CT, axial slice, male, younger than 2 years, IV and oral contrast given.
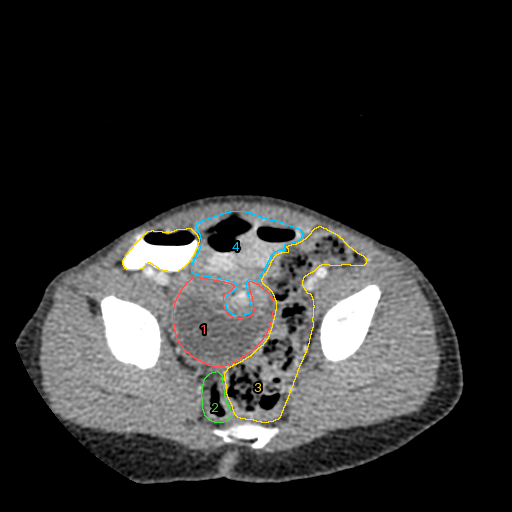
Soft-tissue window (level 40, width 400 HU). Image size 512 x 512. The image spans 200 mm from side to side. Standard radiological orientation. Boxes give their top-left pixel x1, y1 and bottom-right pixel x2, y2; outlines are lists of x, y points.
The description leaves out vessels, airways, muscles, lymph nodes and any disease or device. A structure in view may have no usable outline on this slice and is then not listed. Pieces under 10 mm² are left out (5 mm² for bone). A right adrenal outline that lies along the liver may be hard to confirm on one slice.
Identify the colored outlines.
1: urinary bladder
2: rectum
3: large intestine
4: small intestine
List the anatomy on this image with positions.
- Small intestine: outline [230, 211, 250, 212, 302, 231, 299, 240, 286, 243, 284, 250, 278, 250, 270, 257, 257, 281, 249, 279, 246, 282, 251, 311, 244, 315, 234, 315, 226, 308, 225, 297, 237, 287, 234, 282, 191, 271, 201, 244, 196, 224]
- Large intestine: outline [186, 228, 191, 228, 197, 234, 199, 242, 189, 262, 178, 271, 162, 270, 149, 262, 139, 269, 124, 268, 122, 264, 123, 258, 147, 231, 170, 232]; outline [318, 226, 337, 234, 363, 255, 366, 263, 322, 264, 303, 278, 302, 284, 313, 299, 313, 327, 281, 415, 268, 422, 237, 417, 226, 394, 224, 372, 249, 356, 269, 335, 276, 301, 261, 279, 276, 254, 287, 252, 286, 246, 301, 241]
- Urinary bladder: outline [193, 277, 233, 284, 234, 287, 223, 297, 225, 310, 233, 317, 247, 317, 253, 313, 249, 281, 261, 286, 272, 298, 273, 312, 265, 336, 251, 351, 232, 363, 208, 365, 186, 352, 177, 340, 173, 324, 174, 302, 182, 287]
- Rectum: outline [215, 371, 218, 371, 222, 375, 224, 396, 231, 411, 230, 417, 223, 422, 214, 422, 209, 420, 204, 415, 202, 409, 201, 392, 203, 380, 209, 373]
- Skeleton: outline [112, 295, 120, 300, 138, 305, 155, 318, 159, 328, 160, 346, 157, 360, 151, 367, 142, 369, 135, 364, 125, 363, 112, 353, 106, 337, 106, 327, 101, 308, 102, 300]; outline [248, 424, 259, 426, 266, 429, 277, 429, 277, 431, 261, 447, 252, 446, 257, 441, 257, 437, 237, 437, 230, 432, 227, 434, 227, 437, 230, 441, 225, 441, 221, 435, 214, 432, 215, 430, 226, 431, 237, 426]; outline [368, 285, 377, 286, 380, 295, 362, 342, 353, 353, 344, 359, 329, 360, 323, 352, 320, 340, 320, 330, 325, 315, 338, 302, 359, 292]
- Outer skin contour: outline [223, 195, 261, 195, 300, 204, 339, 220, 408, 257, 438, 294, 457, 339, 462, 384, 451, 409, 414, 439, 377, 459, 342, 471, 285, 482, 218, 479, 143, 482, 121, 473, 85, 446, 48, 405, 24, 363, 20, 338, 27, 321, 58, 275, 111, 240, 174, 206]